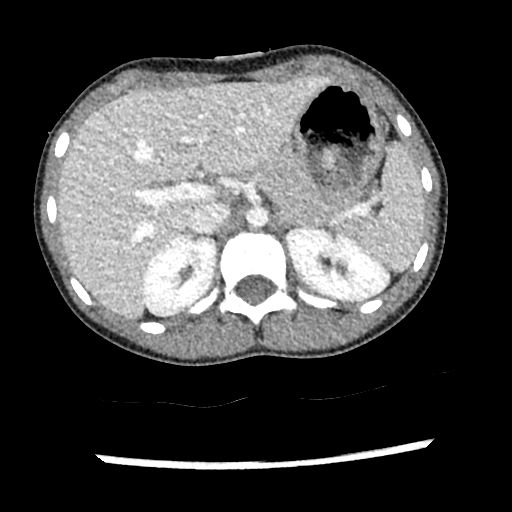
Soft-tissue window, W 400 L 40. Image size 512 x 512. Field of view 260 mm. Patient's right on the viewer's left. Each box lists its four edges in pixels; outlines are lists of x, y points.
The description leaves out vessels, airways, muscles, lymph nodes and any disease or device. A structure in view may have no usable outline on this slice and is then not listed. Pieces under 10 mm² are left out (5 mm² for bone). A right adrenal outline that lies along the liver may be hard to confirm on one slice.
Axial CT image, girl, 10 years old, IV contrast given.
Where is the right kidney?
Outline (182, 234) (204, 235) (213, 240) (216, 257) (212, 280) (205, 293) (193, 304) (178, 313) (161, 317) (150, 312) (145, 305) (142, 296) (143, 275) (154, 254) (168, 241).
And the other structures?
- Liver: outline (312, 75) (326, 76) (329, 81) (311, 96) (280, 151) (263, 168) (241, 176) (202, 175) (177, 179) (143, 187) (134, 193) (140, 203) (153, 208) (176, 202) (196, 202) (203, 206) (188, 219) (187, 228) (166, 239) (145, 264) (140, 276) (142, 312) (138, 317) (124, 317) (98, 301) (83, 284) (68, 258) (59, 219) (62, 167) (85, 120) (111, 100) (138, 90) (213, 83) (281, 83)
- Spinal canal: left=243, top=279, right=267, bottom=300
- Pancreas: outline (291, 138) (303, 173) (319, 200) (330, 203) (352, 198) (356, 201) (353, 206) (343, 211) (327, 225) (283, 224) (273, 202) (256, 182) (257, 175) (280, 155); left=334, top=216, right=365, bottom=231
- Left kidney: outline (299, 228) (321, 230) (332, 236) (340, 233) (349, 237) (386, 269) (389, 274) (388, 283) (377, 294) (358, 301) (339, 299) (312, 290) (298, 274) (288, 250) (287, 234)
- Stomach: outline (332, 82) (356, 88) (368, 99) (382, 127) (384, 149) (377, 172) (360, 192) (324, 200) (318, 197) (304, 171) (294, 128) (314, 95)
- Spleen: outline (394, 140) (399, 141) (411, 157) (419, 177) (424, 204) (423, 228) (417, 251) (409, 266) (401, 272) (388, 268) (346, 233) (374, 217) (379, 211) (386, 155)
- Skeleton: left=47, top=197, right=56, bottom=221; left=55, top=133, right=69, bottom=156; left=71, top=278, right=91, bottom=303; left=141, top=322, right=163, bottom=333; left=190, top=289, right=217, bottom=313; outline (241, 233) (269, 235) (280, 244) (285, 257) (285, 287) (282, 291) (294, 302) (293, 308) (269, 311) (256, 323) (243, 313) (220, 309) (220, 305) (226, 298) (226, 282) (220, 268) (222, 253) (228, 241) with a hole (251, 273) (264, 275) (278, 286) (274, 294) (256, 306) (246, 303) (231, 291) (238, 280); left=300, top=291, right=334, bottom=307; left=360, top=300, right=381, bottom=313; left=397, top=115, right=411, bottom=135; left=414, top=244, right=427, bottom=270; left=421, top=168, right=431, bottom=190
- Outer skin contour: outline (301, 44) (341, 50) (379, 71) (415, 110) (437, 149) (447, 182) (447, 222) (437, 269) (421, 298) (401, 320) (382, 334) (343, 353) (324, 357) (262, 355) (210, 365) (179, 365) (138, 355) (93, 331) (72, 311) (56, 286) (42, 255) (34, 224) (34, 190) (40, 157) (59, 118) (92, 82) (133, 60) (149, 57) (207, 58)